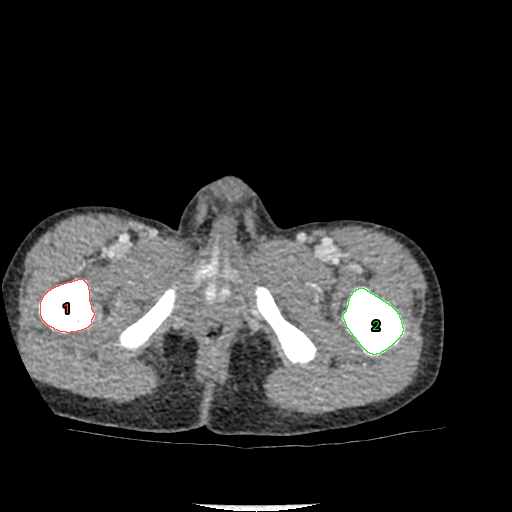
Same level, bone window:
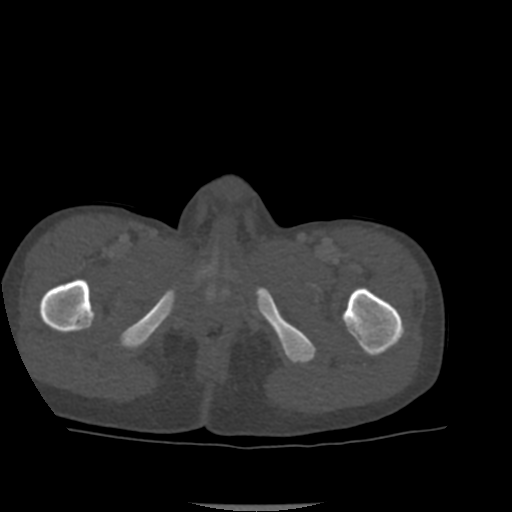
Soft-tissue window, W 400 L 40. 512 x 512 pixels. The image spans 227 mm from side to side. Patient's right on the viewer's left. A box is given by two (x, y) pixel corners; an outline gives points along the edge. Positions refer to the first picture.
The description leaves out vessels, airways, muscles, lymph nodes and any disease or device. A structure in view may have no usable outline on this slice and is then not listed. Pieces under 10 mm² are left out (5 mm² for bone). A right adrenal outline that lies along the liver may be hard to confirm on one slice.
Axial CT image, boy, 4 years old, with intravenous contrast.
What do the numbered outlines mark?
1: right proximal femur
2: left proximal femur
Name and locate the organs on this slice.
Right proximal femur: outline (77, 279) (83, 279) (88, 285) (89, 300) (94, 312) (91, 324) (84, 329) (70, 332) (54, 329) (42, 320) (40, 316) (40, 301) (43, 295) (51, 288). Rectum: outline (209, 318) (218, 318) (226, 322) (226, 331) (224, 337) (219, 349) (214, 355) (211, 355) (208, 352) (204, 338) (204, 324). The left proximal femur is at outline (358, 288) (366, 289) (391, 305) (401, 319) (402, 334) (391, 346) (380, 353) (372, 354) (367, 352) (346, 327) (342, 317) (350, 295). The other bones are at outline (170, 289) (174, 291) (174, 300) (169, 314) (142, 344) (135, 348) (129, 348) (122, 345) (120, 341) (121, 334) (129, 326) (144, 316) (166, 291); outline (259, 287) (263, 287) (269, 292) (280, 315) (288, 323) (301, 331) (313, 344) (315, 353) (312, 359) (303, 363) (299, 361) (293, 362) (284, 353) (277, 334) (257, 307) (256, 290). Skin surface at outline (226, 177) (236, 178) (249, 186) (271, 215) (284, 224) (334, 220) (371, 222) (404, 234) (422, 250) (435, 272) (443, 305) (441, 360) (433, 381) (423, 392) (378, 419) (293, 437) (231, 436) (206, 431) (128, 431) (75, 421) (49, 404) (25, 365) (1, 302) (1, 274) (26, 236) (49, 216) (84, 206) (114, 207) (155, 220) (170, 221) (180, 215) (202, 188).